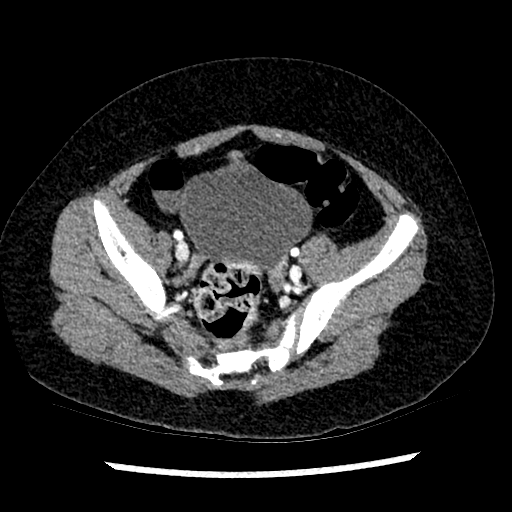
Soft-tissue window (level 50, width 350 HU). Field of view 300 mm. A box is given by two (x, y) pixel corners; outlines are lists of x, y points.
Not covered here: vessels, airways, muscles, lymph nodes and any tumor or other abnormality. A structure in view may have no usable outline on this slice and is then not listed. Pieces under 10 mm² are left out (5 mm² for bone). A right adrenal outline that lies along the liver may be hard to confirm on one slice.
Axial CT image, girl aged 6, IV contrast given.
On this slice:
| Organ or tissue | Where |
|---|---|
| Large intestine | (148, 157)-(185, 215); outline (266, 142) (304, 146) (342, 160) (361, 195) (352, 216) (333, 229) (319, 225) (310, 202) (300, 188) (271, 179) (257, 167) (253, 157) (254, 150) (259, 144) |
| Gonads (ovaries) | outline (193, 251) (204, 256) (205, 261) (201, 265) (197, 276) (193, 281) (181, 286) (175, 286) (171, 280) (172, 276) (181, 272) (189, 263); outline (285, 259) (287, 260) (285, 278) (282, 289) (278, 293) (273, 290) (268, 283) (266, 273) (277, 268) |
| Urinary bladder | outline (235, 162) (247, 162) (267, 179) (294, 190) (311, 211) (311, 224) (306, 236) (271, 269) (200, 252) (180, 217) (179, 204) (188, 180) |
| Rectum | outline (212, 260) (240, 262) (254, 266) (262, 273) (259, 316) (252, 324) (247, 340) (238, 346) (221, 346) (213, 341) (200, 326) (193, 307) (197, 280) (204, 267) |
| Skeleton | outline (95, 200) (106, 208) (130, 247) (154, 270) (160, 279) (165, 300) (159, 312) (151, 310) (142, 301) (109, 258) (99, 235) (93, 211); outline (292, 316) (294, 317) (293, 320) (295, 322) (294, 339) (293, 343) (288, 348) (289, 356) (287, 361) (279, 369) (273, 371) (270, 368) (268, 357) (266, 355) (261, 355) (256, 358) (246, 370) (221, 372) (218, 375) (218, 378) (222, 382) (219, 385) (212, 383) (206, 377) (190, 372) (190, 362) (188, 359) (190, 357) (192, 357) (202, 368) (210, 370) (219, 365) (217, 358) (219, 354) (244, 350) (257, 352) (264, 349) (276, 348) (280, 344) (286, 331) (288, 321); (252, 380)-(256, 383); outline (402, 215) (408, 215) (417, 226) (408, 244) (388, 266) (352, 287) (339, 300) (318, 335) (303, 351) (298, 353) (296, 348) (299, 341) (300, 326) (312, 295) (322, 286) (343, 281) (365, 267) (381, 251) |
| Outer skin contour | outline (255, 56) (311, 60) (356, 74) (396, 98) (436, 138) (465, 190) (491, 263) (493, 311) (479, 346) (445, 382) (415, 405) (358, 427) (301, 439) (245, 441) (173, 431) (108, 415) (49, 390) (29, 372) (1, 298) (1, 227) (22, 195) (67, 140) (107, 103) (131, 88) (172, 70) (212, 60) |